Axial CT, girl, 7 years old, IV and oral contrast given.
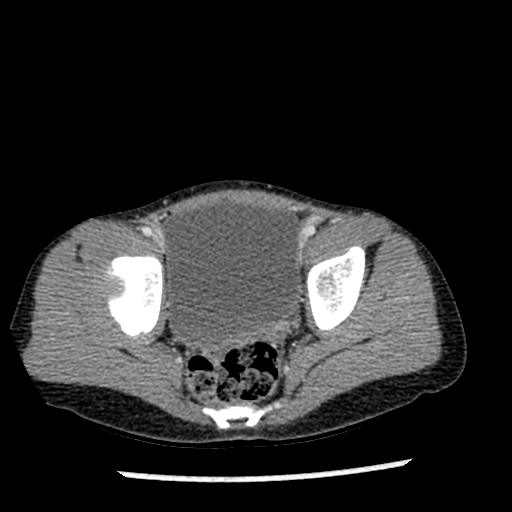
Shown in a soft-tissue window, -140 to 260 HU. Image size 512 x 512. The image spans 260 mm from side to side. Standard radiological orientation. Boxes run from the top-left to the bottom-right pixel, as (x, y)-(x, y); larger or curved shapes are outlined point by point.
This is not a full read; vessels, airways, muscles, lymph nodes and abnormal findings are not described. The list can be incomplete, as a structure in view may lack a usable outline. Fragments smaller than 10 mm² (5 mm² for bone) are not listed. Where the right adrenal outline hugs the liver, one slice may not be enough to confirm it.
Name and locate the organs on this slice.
Urinary bladder at outline (224, 202) (288, 210) (295, 215) (297, 297) (291, 309) (275, 321) (212, 344) (194, 345) (180, 340) (173, 330) (164, 226) (182, 212). Rectum at outline (252, 339) (269, 340) (282, 352) (280, 378) (268, 398) (219, 406) (200, 402) (191, 396) (184, 376) (186, 358) (191, 352). Bones: outline (122, 256) (153, 257) (161, 266) (162, 289) (158, 318) (149, 331) (145, 333) (141, 331) (135, 336) (122, 330) (120, 324) (111, 314) (108, 303) (110, 299) (120, 296) (124, 291) (125, 287) (121, 283) (123, 280) (108, 273) (112, 270) (112, 261); outline (232, 406) (241, 406) (242, 407) (247, 406) (254, 411) (265, 410) (268, 408) (270, 408) (267, 409) (259, 417) (257, 422) (251, 426) (246, 424) (249, 419) (248, 417) (247, 416) (243, 416) (237, 418) (229, 418) (227, 419) (226, 421) (229, 425) (224, 428) (220, 427) (216, 423) (215, 420) (209, 414) (205, 413) (203, 411) (204, 408) (208, 408) (218, 411); outline (354, 246) (361, 248) (364, 252) (364, 271) (356, 302) (343, 320) (332, 328) (323, 330) (316, 324) (312, 314) (307, 287) (308, 274) (315, 265) (343, 255). The skin surface is at outline (219, 180) (264, 182) (320, 200) (372, 210) (414, 235) (437, 262) (459, 310) (465, 333) (466, 357) (458, 378) (440, 391) (367, 421) (320, 435) (284, 441) (158, 441) (99, 425) (47, 401) (26, 368) (12, 327) (24, 281) (40, 252) (60, 234) (84, 220) (134, 208) (188, 186).